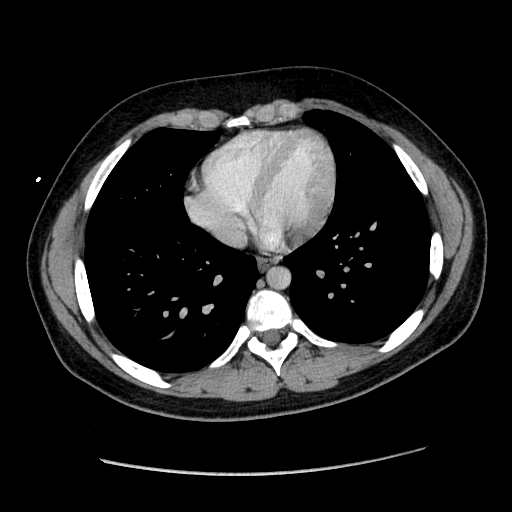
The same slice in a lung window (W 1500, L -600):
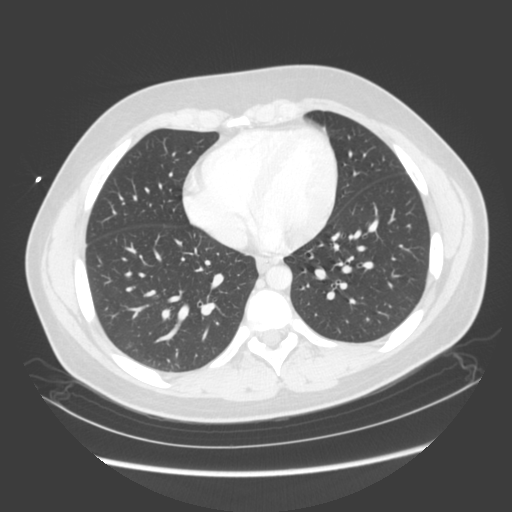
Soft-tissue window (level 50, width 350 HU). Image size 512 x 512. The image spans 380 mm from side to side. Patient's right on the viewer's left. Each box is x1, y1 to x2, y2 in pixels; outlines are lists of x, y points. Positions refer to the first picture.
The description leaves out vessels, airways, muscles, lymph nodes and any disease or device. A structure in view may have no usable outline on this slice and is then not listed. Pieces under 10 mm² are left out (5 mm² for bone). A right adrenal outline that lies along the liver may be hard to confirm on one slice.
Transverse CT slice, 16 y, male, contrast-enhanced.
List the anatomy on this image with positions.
Spinal canal: outline [270, 329, 275, 329, 279, 333, 279, 340, 277, 343, 273, 345, 267, 344, 263, 339, 263, 333]
Right lung: outline [158, 128, 219, 134, 218, 139, 193, 164, 183, 182, 183, 209, 191, 224, 225, 246, 252, 256, 258, 274, 245, 303, 243, 317, 229, 344, 215, 358, 189, 371, 155, 369, 121, 351, 108, 338, 98, 320, 86, 272, 86, 226, 92, 207, 120, 159, 143, 136] with a hole [217, 273, 224, 278, 213, 288, 211, 282] with a hole [173, 295, 180, 298, 171, 302, 169, 299] with a hole [204, 303, 215, 305, 206, 316, 200, 307] with a hole [183, 305, 188, 307, 188, 314, 180, 321, 177, 312] with a hole [133, 307, 141, 308, 136, 316, 133, 315] with a hole [164, 309, 170, 311, 165, 319, 161, 316] with a hole [176, 326, 178, 328, 171, 338, 159, 338]
Left lung: outline [311, 110, 328, 110, 346, 116, 380, 138, 405, 169, 421, 197, 427, 216, 429, 263, 421, 298, 394, 329, 372, 341, 354, 343, 329, 339, 311, 328, 290, 300, 292, 272, 284, 258, 310, 241, 326, 224, 334, 207, 338, 178, 336, 158, 326, 129, 304, 118] with a hole [376, 219, 376, 230, 370, 232, 367, 228] with a hole [358, 230, 360, 235, 350, 239, 349, 236] with a hole [366, 261, 372, 263, 368, 269, 363, 266] with a hole [344, 265, 351, 268, 347, 273, 341, 270] with a hole [317, 269, 326, 273, 322, 280, 315, 275] with a hole [329, 291, 334, 293, 330, 300, 327, 298]
Heart: outline [273, 124, 302, 124, 322, 134, 335, 162, 334, 198, 326, 220, 311, 237, 280, 255, 253, 255, 227, 245, 192, 223, 184, 207, 184, 185, 196, 161, 221, 137, 238, 128]
Esophagus: x1=258 y1=259 x2=272 y2=273
Skeleton: outline [79, 261, 81, 262, 85, 270, 85, 275, 91, 297, 91, 303, 93, 307, 93, 314, 89, 319, 87, 319, 82, 313, 76, 294, 75, 269, 76, 264]; outline [127, 140, 129, 141, 127, 147, 107, 174, 91, 204, 88, 207, 86, 207, 85, 202, 87, 191, 101, 165, 113, 151]; outline [114, 356, 121, 356, 154, 371, 163, 382, 169, 385, 167, 387, 158, 387, 139, 380, 120, 367, 115, 361]; outline [243, 326, 245, 326, 249, 330, 248, 336, 227, 361, 221, 365, 212, 366, 212, 363, 229, 348, 234, 341, 238, 331]; x1=228 y1=117 x2=248 y2=125; outline [263, 290, 274, 292, 280, 295, 286, 301, 291, 316, 290, 320, 285, 325, 278, 328, 271, 327, 265, 330, 259, 330, 256, 328, 262, 324, 260, 319, 256, 318, 254, 315, 251, 317, 248, 316, 248, 309, 251, 299]; outline [290, 333, 293, 333, 297, 336, 296, 343, 288, 352, 281, 363, 279, 374, 276, 373, 274, 367, 266, 359, 254, 353, 248, 346, 248, 342, 254, 337, 259, 342, 265, 344, 264, 349, 266, 351, 280, 349, 282, 346, 282, 341]; outline [296, 319, 301, 321, 314, 335, 323, 340, 332, 342, 334, 345, 324, 346, 310, 341, 302, 333, 295, 330, 292, 326, 293, 321]; outline [418, 311, 420, 311, 422, 315, 419, 323, 414, 330, 395, 347, 388, 351, 381, 351, 381, 348, 389, 340, 392, 333, 409, 317]; outline [396, 146, 400, 148, 410, 158, 421, 173, 427, 187, 425, 193, 419, 189, 407, 171, 395, 149]; outline [435, 234, 439, 236, 443, 250, 441, 270, 437, 277, 430, 270, 430, 248, 432, 238]
Outer skin contour: outline [285, 66, 332, 68, 379, 87, 419, 117, 468, 170, 479, 190, 487, 226, 483, 290, 471, 323, 452, 344, 395, 379, 357, 397, 300, 413, 245, 421, 191, 421, 148, 413, 112, 399, 73, 375, 60, 361, 28, 283, 28, 242, 56, 177, 94, 123, 116, 104, 139, 91, 177, 80]